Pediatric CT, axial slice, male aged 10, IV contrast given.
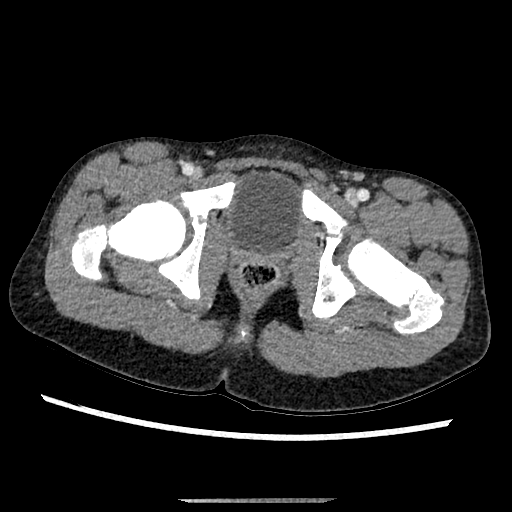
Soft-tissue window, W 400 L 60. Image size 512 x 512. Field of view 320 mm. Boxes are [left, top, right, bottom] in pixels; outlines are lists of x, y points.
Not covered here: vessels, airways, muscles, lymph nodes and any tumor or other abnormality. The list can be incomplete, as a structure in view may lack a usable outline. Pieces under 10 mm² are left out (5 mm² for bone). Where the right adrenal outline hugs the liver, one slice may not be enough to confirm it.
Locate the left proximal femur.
Outline 366,238 374,240 407,268 421,276 431,290 442,297 444,303 439,307 441,318 435,324 423,331 407,334 402,334 394,328 396,320 402,320 411,314 408,305 398,307 390,303 359,281 347,265 353,247; 17.5 cm².
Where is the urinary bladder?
Outline 260,171 281,174 300,185 299,231 293,249 284,255 238,253 230,248 227,240 227,219 237,184 244,176; 21.6 cm².
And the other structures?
- Right proximal femur: outline 156,199 173,205 185,221 184,239 175,253 159,260 145,260 124,255 108,244 100,253 97,267 101,279 88,279 75,270 71,248 81,230 98,224 110,226 136,205; 20.1 cm²
- Rectum: [236, 258, 280, 299]; 5.7 cm²
- Other bones: outline 230,181 234,183 234,187 227,206 212,208 207,213 208,225 205,229 198,264 200,296 197,299 190,299 158,270 163,263 177,257 193,239 193,218 183,204 181,194 214,187; outline 306,189 327,204 346,223 341,228 342,237 334,248 332,263 335,266 339,265 340,270 353,285 355,294 327,318 317,317 312,311 312,306 319,277 319,259 325,249 328,234 322,221 311,220 303,212 302,196
- Skin surface: outline 255,134 299,140 359,166 413,174 437,184 459,201 477,234 490,323 489,343 475,364 424,391 382,405 348,411 285,411 240,399 225,389 222,380 212,390 181,391 127,377 31,333 19,322 10,305 12,275 56,187 84,155 100,146 132,138 150,136 216,142